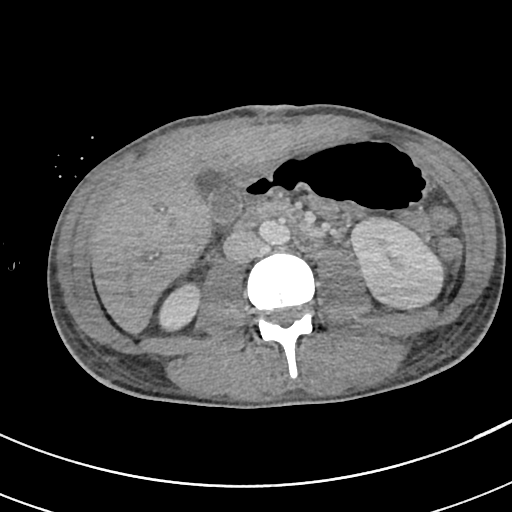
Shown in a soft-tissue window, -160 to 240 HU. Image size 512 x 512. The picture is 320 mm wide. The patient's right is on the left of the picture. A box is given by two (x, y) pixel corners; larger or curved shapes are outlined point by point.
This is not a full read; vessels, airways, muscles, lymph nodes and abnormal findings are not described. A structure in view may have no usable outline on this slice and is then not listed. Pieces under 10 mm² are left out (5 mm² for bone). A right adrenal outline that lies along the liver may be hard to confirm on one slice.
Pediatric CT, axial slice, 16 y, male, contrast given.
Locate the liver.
Outline (292, 121) (350, 123) (368, 134) (289, 155) (242, 186) (230, 182) (215, 167) (200, 167) (193, 182) (211, 222) (207, 244) (163, 289) (144, 329) (134, 334) (123, 328) (102, 301) (90, 255) (95, 219) (121, 179) (141, 159) (170, 144) (231, 128).
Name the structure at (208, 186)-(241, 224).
Gallbladder.
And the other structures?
- Right kidney: (159, 283)-(199, 331)
- Duodenum: outline (286, 208) (294, 208) (301, 212) (300, 220) (297, 226) (305, 234) (322, 241) (321, 245) (318, 248) (312, 251) (304, 251) (297, 247) (294, 244) (292, 232) (287, 219) (281, 216) (269, 217) (256, 227) (249, 230) (234, 229) (237, 221) (247, 211) (279, 211); (243, 176)-(273, 197)
- Pancreas: (258, 203)-(287, 210)
- Stomach: outline (368, 138) (397, 144) (420, 165) (427, 178) (428, 189) (418, 205) (397, 212) (373, 211) (348, 202) (323, 199) (302, 189) (281, 192) (272, 184) (270, 173) (289, 157) (331, 144)
- Small bowel: outline (308, 195) (311, 195) (326, 202) (349, 204) (361, 208) (366, 213) (362, 217) (357, 218) (344, 213) (341, 216) (333, 219) (325, 219) (311, 208) (307, 200); (396, 211)-(430, 231)
- Left kidney: outline (368, 216) (387, 218) (401, 224) (435, 254) (442, 268) (443, 280) (439, 292) (430, 302) (418, 307) (402, 308) (388, 305) (372, 294) (351, 238) (352, 229)
- Large bowel: (427, 205)-(457, 234); (437, 236)-(461, 262)
- Bone: outline (276, 253) (289, 254) (306, 263) (313, 277) (314, 292) (308, 301) (298, 305) (274, 307) (270, 310) (258, 309) (248, 297) (248, 279) (253, 267) (258, 262); outline (306, 314) (309, 314) (311, 317) (311, 331) (309, 333) (301, 333) (296, 338) (294, 344) (294, 353) (297, 374) (295, 377) (292, 377) (289, 373) (288, 362) (283, 346) (278, 341) (265, 340) (262, 337) (259, 328) (259, 321) (262, 319) (266, 322) (276, 324) (282, 328) (288, 328) (296, 320) (301, 319)
- Body surface (skin): outline (251, 104) (335, 104) (357, 108) (443, 140) (476, 168) (491, 189) (501, 213) (505, 234) (505, 271) (495, 315) (484, 336) (465, 357) (422, 381) (366, 397) (331, 403) (241, 409) (155, 401) (128, 395) (98, 381) (72, 356) (58, 333) (50, 309) (47, 267) (56, 222) (74, 189) (103, 160) (164, 124)